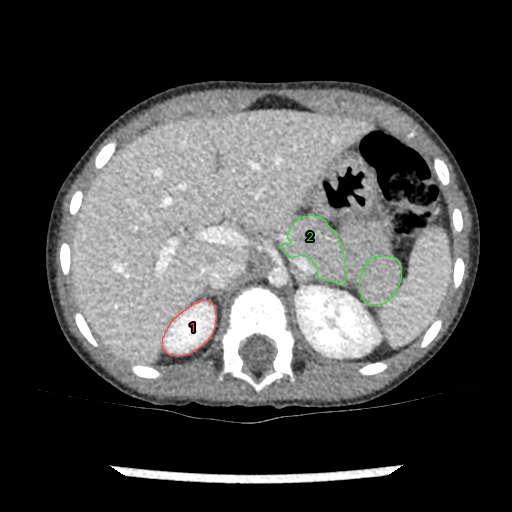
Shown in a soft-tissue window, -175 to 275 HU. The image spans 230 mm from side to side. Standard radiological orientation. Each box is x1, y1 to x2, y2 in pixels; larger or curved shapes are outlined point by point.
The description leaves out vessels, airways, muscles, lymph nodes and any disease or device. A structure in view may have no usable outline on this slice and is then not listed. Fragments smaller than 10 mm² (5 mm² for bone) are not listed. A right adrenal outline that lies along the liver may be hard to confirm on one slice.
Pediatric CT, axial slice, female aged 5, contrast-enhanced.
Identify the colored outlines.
1: right kidney
2: pancreas
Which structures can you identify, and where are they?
| Structure | Location |
|---|---|
| Liver | outline [268, 110, 341, 116, 365, 120, 374, 126, 324, 166, 285, 230, 254, 234, 227, 223, 199, 227, 192, 236, 195, 240, 243, 247, 248, 252, 247, 259, 230, 258, 210, 268, 205, 289, 178, 311, 163, 329, 159, 339, 160, 352, 155, 361, 139, 364, 114, 355, 95, 334, 72, 286, 72, 241, 94, 181, 118, 152, 153, 128, 185, 120]; 79.7 cm² |
| Right kidney | outline [201, 300, 209, 300, 215, 308, 216, 320, 211, 336, 200, 347, 185, 355, 176, 356, 166, 353, 161, 343, 170, 322, 180, 312]; 4.3 cm² |
| Right adrenal gland | x1=208 y1=289 x2=224 y2=296 |
| Spinal canal | outline [253, 335, 263, 336, 272, 343, 275, 348, 275, 355, 271, 363, 266, 368, 257, 371, 250, 369, 245, 363, 242, 356, 242, 350, 249, 338] |
| Pancreas | outline [308, 215, 324, 219, 335, 231, 344, 257, 345, 282, 343, 285, 317, 278, 315, 276, 318, 269, 311, 260, 304, 255, 289, 257, 282, 249, 280, 245, 282, 243, 291, 242, 287, 238, 287, 234, 294, 222, 298, 218]; outline [378, 255, 396, 258, 400, 263, 401, 278, 395, 293, 389, 300, 382, 304, 368, 304, 361, 296, 359, 290, 359, 278, 366, 263, 372, 257]; 8.9 cm² |
| Left kidney | outline [308, 284, 338, 288, 356, 298, 378, 327, 382, 336, 379, 344, 367, 355, 356, 359, 334, 359, 316, 352, 300, 330, 294, 309, 296, 291]; 9.9 cm² |
| Left adrenal gland | x1=295 y1=270 x2=308 y2=283 |
| Stomach | outline [347, 151, 355, 152, 369, 168, 376, 187, 376, 208, 373, 213, 366, 216, 328, 220, 313, 210, 307, 197, 330, 162, 339, 154]; 7.2 cm² |
| Small intestine | outline [376, 213, 380, 215, 391, 240, 392, 253, 378, 253, 370, 256, 359, 271, 357, 288, 354, 290, 348, 289, 346, 288, 348, 282, 346, 276, 346, 256, 338, 233, 338, 225, 345, 220, 368, 217]; 4.7 cm² |
| Large intestine | outline [379, 127, 421, 154, 431, 166, 439, 185, 440, 196, 433, 207, 434, 220, 416, 235, 394, 236, 389, 232, 374, 173, 356, 146, 360, 137]; 11.3 cm² |
| Spleen | outline [435, 226, 445, 232, 450, 247, 451, 265, 445, 293, 435, 316, 426, 328, 405, 345, 391, 347, 384, 338, 376, 312, 391, 301, 407, 281, 411, 254, 416, 242, 426, 230]; 10.1 cm² |
| Bones | x1=59 y1=244 x2=70 y2=274; x1=69 y1=191 x2=82 y2=214; x1=75 y1=313 x2=97 y2=346; x1=95 y1=143 x2=115 y2=168; x1=133 y1=365 x2=159 y2=378; outline [256, 289, 268, 291, 281, 302, 286, 320, 285, 329, 293, 339, 289, 363, 292, 374, 285, 373, 259, 390, 245, 379, 224, 371, 222, 342, 230, 327, 232, 307, 245, 292] with a hole [254, 332, 270, 337, 277, 348, 273, 362, 275, 371, 259, 384, 255, 384, 241, 372, 242, 360, 238, 355, 240, 341]; x1=360 y1=362 x2=386 y2=375; x1=421 y1=320 x2=441 y2=347; x1=434 y1=159 x2=449 y2=184; x1=452 y1=209 x2=462 y2=231; x1=453 y1=258 x2=464 y2=287 |
| Skin surface | outline [224, 80, 345, 81, 381, 90, 406, 104, 427, 122, 448, 148, 467, 183, 477, 213, 479, 254, 465, 308, 442, 346, 402, 383, 375, 399, 339, 407, 153, 404, 133, 398, 103, 379, 77, 354, 60, 327, 48, 286, 46, 244, 52, 209, 67, 176, 96, 138, 135, 105, 177, 86] |